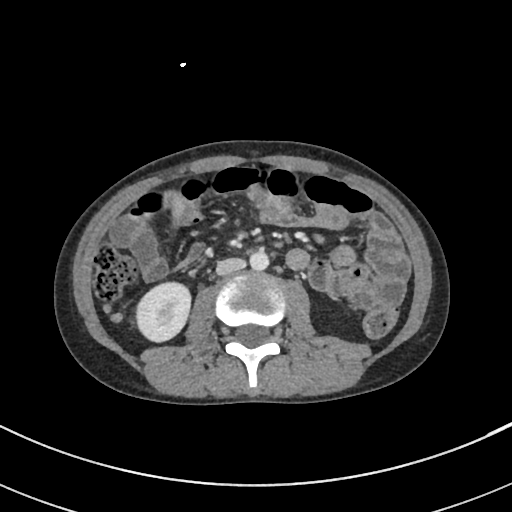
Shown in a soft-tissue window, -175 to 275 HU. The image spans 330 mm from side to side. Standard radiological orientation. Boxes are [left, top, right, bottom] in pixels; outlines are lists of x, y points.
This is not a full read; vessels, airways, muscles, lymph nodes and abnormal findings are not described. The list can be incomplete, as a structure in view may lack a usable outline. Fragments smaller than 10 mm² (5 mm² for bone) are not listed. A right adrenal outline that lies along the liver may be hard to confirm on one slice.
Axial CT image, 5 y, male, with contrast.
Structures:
[{"structure": "small intestine", "location": ["outline 231,165 286,168 293,171 300,182 312,174 329,176 369,195 374,207 399,234 410,260 411,270 402,302 362,309 344,296 331,297 314,289 305,268 293,270 285,262 287,252 293,248 305,250 310,260 327,260 331,249 347,244 353,249 355,258 364,263 363,252 370,230 366,220 354,218 341,230 263,224 258,220 259,209 243,191 218,194 207,191 200,203 200,210 206,217 192,225 181,225 174,236 169,234 171,209 152,215 149,226 157,238 157,252 166,259 170,269 185,257 192,242 204,242 205,247 187,265 155,281 144,281 138,259 128,247 117,247 111,238 111,224 126,214 145,192 177,189 183,180 190,177 208,180 219,169"], "area": "about 77.1 cm² on this slice"},
{"structure": "large intestine", "location": ["[92, 238, 139, 301]", "[103, 304, 122, 322]", "[362, 306, 400, 339]"], "area": "about 13.0 cm² on this slice"},
{"structure": "right kidney", "location": ["outline 167,282 178,282 187,289 190,296 189,311 183,326 175,335 163,341 153,341 140,331 136,320 136,309 140,300 148,291"], "area": "about 10.5 cm² on this slice"},
{"structure": "skeleton", "location": ["outline 232,283 235,284 237,292 234,293 226,302 232,310 236,312 239,310 253,311 266,316 272,314 277,309 278,306 276,302 282,302 284,304 283,315 280,320 273,325 267,326 252,322 243,323 240,325 228,325 225,323 216,314 216,302 218,296 224,288 228,287 228,284", "outline 231,342 237,342 248,349 253,349 265,343 272,342 278,345 279,352 277,354 265,355 258,362 256,369 255,386 251,387 249,384 249,376 245,363 237,356 229,354 226,351 226,345"]},
{"structure": "outer skin contour", "location": ["outline 227,140 286,140 335,150 382,176 421,212 445,258 449,306 436,345 415,369 379,389 327,401 185,405 143,399 117,391 96,379 75,359 60,333 54,308 56,266 74,224 99,196 136,169 181,150"]}]